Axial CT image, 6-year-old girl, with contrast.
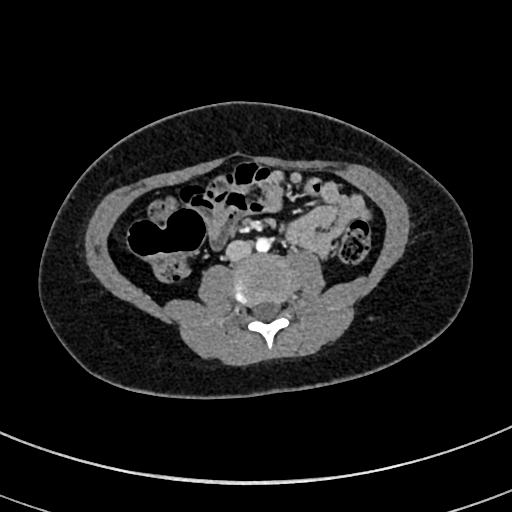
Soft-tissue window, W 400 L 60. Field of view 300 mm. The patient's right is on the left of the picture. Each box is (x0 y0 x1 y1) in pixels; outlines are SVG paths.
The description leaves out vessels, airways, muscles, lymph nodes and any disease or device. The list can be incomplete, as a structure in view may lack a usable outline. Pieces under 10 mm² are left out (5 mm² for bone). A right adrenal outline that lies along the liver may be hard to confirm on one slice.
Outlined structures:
| Structure | Location |
|---|---|
| Small bowel | outline M250 160L271 170L283 171L284 178L280 184L283 187L282 208L278 212L242 217L232 229L223 248L214 251L209 244L207 220L198 209L188 204L189 201L193 196L207 191L221 193L227 190L229 184L226 173L232 172L238 162Z; outline M310 176H318L324 182L334 180L341 195L361 194L366 207L372 214L370 220L365 217H355L349 220L342 232L332 240L329 255L325 260L320 259L315 252L305 247L290 243L285 237L287 224L291 220L324 203L319 195H309L304 190Z; (290 172 301 183); area 27.6 cm² |
| Large bowel | outline M217 176L225 178V190L213 192L207 189L193 195L187 202L190 208L203 216L207 226L203 244L186 259L191 273L177 281H162L153 274L146 261L128 250L125 244L127 225L135 218L146 217V207L152 200L166 196L184 184H198L205 188Z; (338 218 371 264); area 23.1 cm² |
| Bone | (236 293 245 302); outline M280 318H285L288 321V324L285 327L280 328L273 335L272 344L270 347L268 346L265 337L261 333L248 328V325L253 321H259L264 324H269Z |
| Body surface (skin) | outline M229 101L291 106L352 124L406 155L448 191L467 222L473 265L469 289L459 312L436 338L401 361L357 379L312 389L233 399H179L123 389L91 374L67 351L44 314L38 290L44 244L67 194L106 150L135 130L183 110Z |